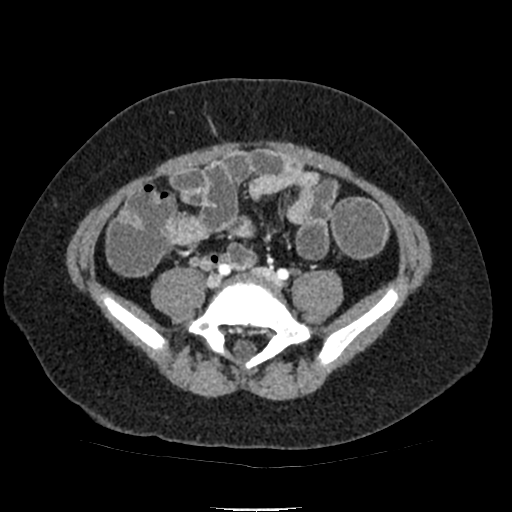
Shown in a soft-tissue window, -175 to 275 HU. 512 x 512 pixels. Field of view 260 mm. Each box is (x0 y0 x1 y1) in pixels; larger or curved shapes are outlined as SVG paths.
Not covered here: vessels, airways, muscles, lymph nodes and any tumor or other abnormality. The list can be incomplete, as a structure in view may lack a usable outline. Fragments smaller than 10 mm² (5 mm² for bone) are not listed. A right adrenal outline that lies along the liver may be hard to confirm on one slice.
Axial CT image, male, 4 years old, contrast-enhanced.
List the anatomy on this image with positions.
Small intestine: outline M254 148L286 154L298 159L305 170H314L322 178L332 177L338 181L326 222L329 248L322 258L306 259L297 253L295 236L300 227L288 219L286 209L298 198V187L290 185L254 201L248 191L251 175L238 186V211L248 215L256 225L254 237H235L219 231L197 244L172 243L174 218L177 215H194L201 209L180 199L179 192L169 184L171 174L179 169L206 166L235 150Z; outline M231 242L241 244L252 250L258 257L256 263L244 270H237L229 263H219L209 270H204L197 266L190 265L189 262L191 258L202 256L208 252H222Z. Large intestine at outline M148 182L175 196L169 248L147 274L121 275L113 271L108 264L106 228L130 193Z; outline M351 196L365 197L374 201L381 208L387 220L388 235L385 243L378 253L368 258H356L345 253L338 245L332 232L331 218L336 204L343 198Z. The bones are at outline M106 297L112 299L139 320L155 330L164 340L162 346L160 348L155 349L148 345L116 318L104 303V299Z; outline M237 283H252L268 291L299 324L307 328L309 337L287 345L273 356L248 368L246 363L260 353L277 332L270 327L250 323L220 324L217 329L223 335V352L214 350L201 334L190 331L189 327L206 312L220 292Z; outline M390 289H392L397 294L395 303L357 334L335 359L323 364L319 358V355L330 335L347 326L369 311Z. Skin surface: outline M220 78L314 82L341 90L371 105L402 129L423 152L453 193L473 230L491 294V331L485 351L475 366L451 388L371 435L330 447L273 450L190 446L115 431L85 414L55 387L1 299V275L18 234L40 195L66 161L106 122L139 100L184 84Z.